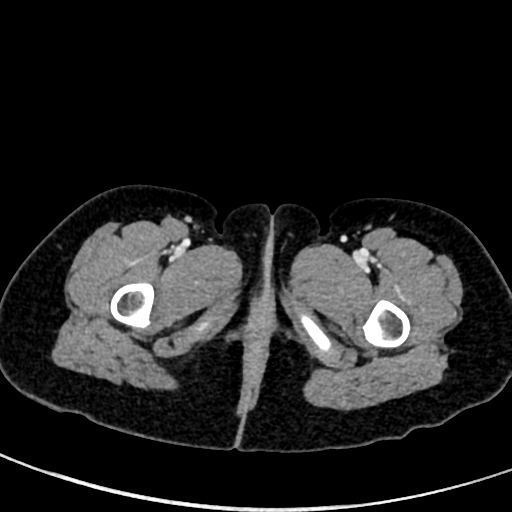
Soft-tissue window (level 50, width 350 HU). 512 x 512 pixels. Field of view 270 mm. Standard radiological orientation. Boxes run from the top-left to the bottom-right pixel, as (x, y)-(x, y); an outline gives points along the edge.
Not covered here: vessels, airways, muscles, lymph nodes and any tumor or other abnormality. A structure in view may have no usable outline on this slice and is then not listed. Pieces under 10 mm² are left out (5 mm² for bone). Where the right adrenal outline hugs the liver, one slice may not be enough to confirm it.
Transverse CT slice, 4 y, female, contrast given.
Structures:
| Structure | Location |
|---|---|
| Upper right femur | (109, 282)-(154, 328) |
| Upper left femur | (362, 299)-(410, 347) |
| Remaining bones | outline (304, 316) (309, 318) (327, 338) (329, 342) (329, 346) (327, 349) (322, 349) (310, 335) (302, 321) (302, 318) |
| Body surface (skin) | outline (130, 184) (188, 191) (221, 211) (252, 203) (296, 204) (325, 215) (346, 202) (386, 197) (425, 203) (451, 214) (476, 235) (510, 282) (510, 384) (486, 403) (402, 439) (351, 451) (307, 455) (208, 452) (160, 445) (107, 431) (80, 417) (52, 410) (28, 399) (1, 378) (1, 289) (35, 246) (69, 213) (101, 192) |